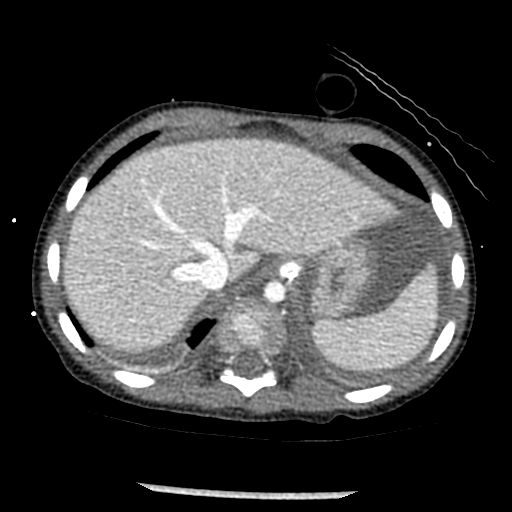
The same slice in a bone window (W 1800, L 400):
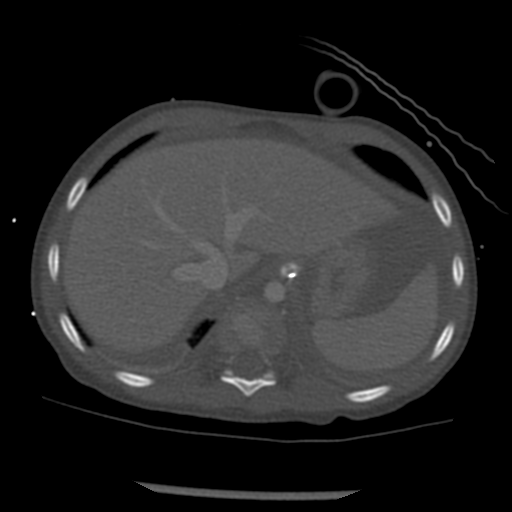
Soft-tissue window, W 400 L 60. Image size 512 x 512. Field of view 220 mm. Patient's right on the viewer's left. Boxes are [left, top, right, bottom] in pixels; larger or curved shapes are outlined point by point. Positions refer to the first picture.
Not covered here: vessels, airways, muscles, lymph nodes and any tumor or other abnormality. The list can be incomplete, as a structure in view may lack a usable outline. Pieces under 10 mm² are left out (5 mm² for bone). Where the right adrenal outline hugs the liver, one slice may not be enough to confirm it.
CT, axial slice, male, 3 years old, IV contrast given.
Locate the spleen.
Outline 430,262 437,280 437,316 431,337 417,355 389,369 366,371 341,367 321,353 312,333 317,320 346,319 383,311.
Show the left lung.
Outline 357,146 372,146 394,154 403,161 415,175 423,188 424,196 420,196 406,189 395,181 377,172 354,152 354,148.
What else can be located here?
- Liver: outline 210,139 257,139 296,146 363,182 399,213 313,255 262,251 257,263 233,280 228,279 230,264 224,249 212,241 193,239 188,243 195,256 177,264 171,275 179,282 199,284 208,293 179,331 167,342 143,350 127,350 103,343 79,318 64,282 66,243 78,210 105,181 137,156 171,144
- Right lung: outline 144,139 147,139 125,156 121,157 107,172 97,180 94,180 101,168 113,156; [192, 321, 210, 343]
- Spinal canal: [234, 348, 264, 374]
- Esophagus: [270, 258, 302, 280]
- Stomach: outline 353,240 364,240 371,244 375,251 376,268 369,288 351,309 342,314 329,317 314,315 311,311 310,298 312,273 316,262 329,250
- Skeleton: [47, 243, 59, 281]; [59, 313, 85, 352]; [66, 177, 87, 210]; [114, 371, 153, 387]; outline 226,370 230,370 235,376 245,378 248,380 261,377 268,372 272,372 275,383 270,386 263,386 251,395 246,396 234,385 221,380 220,378; [346, 385, 390, 402]; [429, 322, 454, 360]; [432, 193, 451, 227]; [451, 254, 464, 287]
- Outer skin contour: outline 178,100 280,112 327,110 350,114 391,128 430,157 457,200 471,239 476,272 475,310 467,340 456,360 434,385 404,405 374,417 324,423 247,423 130,405 86,385 66,368 38,322 32,299 32,259 44,214 67,173 104,134 145,108